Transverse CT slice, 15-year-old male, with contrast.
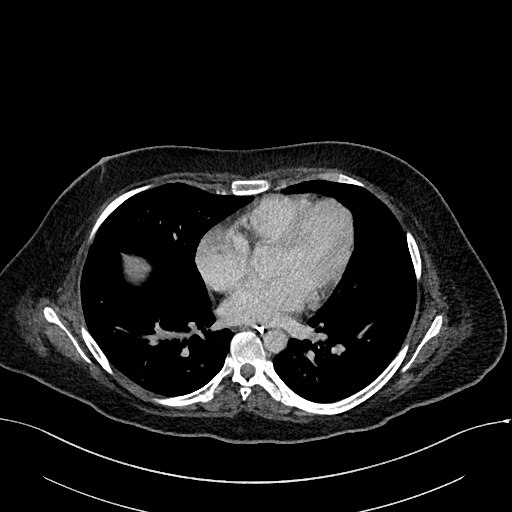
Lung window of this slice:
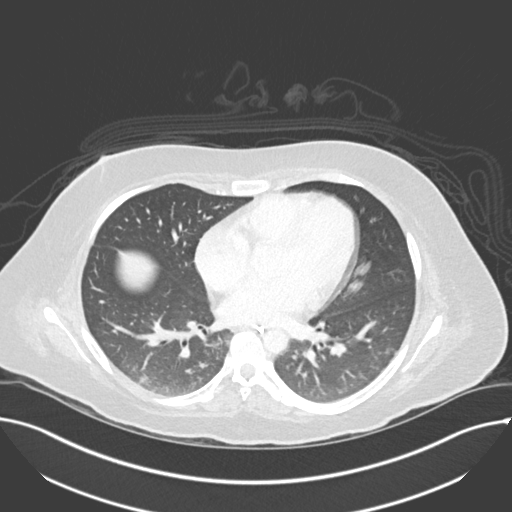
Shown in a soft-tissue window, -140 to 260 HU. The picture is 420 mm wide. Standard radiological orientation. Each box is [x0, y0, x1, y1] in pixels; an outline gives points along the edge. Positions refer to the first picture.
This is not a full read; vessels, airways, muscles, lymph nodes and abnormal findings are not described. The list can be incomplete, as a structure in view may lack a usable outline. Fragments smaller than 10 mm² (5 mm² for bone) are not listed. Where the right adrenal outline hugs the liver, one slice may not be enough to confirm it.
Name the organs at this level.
Right lung, liver, heart, spinal canal, esophagus and left lung.
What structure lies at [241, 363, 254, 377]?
Spinal canal.
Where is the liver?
At [121, 253, 149, 284]; about 4.4 cm² on this slice.
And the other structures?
Right lung: outline 177,182 209,194 246,196 250,200 212,225 200,237 195,248 193,261 207,292 213,322 202,329 195,321 189,321 185,330 177,331 163,328 158,320 153,323 152,333 137,336 146,340 149,346 156,346 163,340 178,340 181,344 193,336 205,341 205,333 224,329 232,333 226,341 228,349 221,368 206,383 187,393 164,395 142,385 145,377 139,381 132,380 106,356 86,323 80,284 88,252 104,221 129,198 with a hole 120,251 140,253 154,264 152,277 141,288 131,288 122,280 119,273 with a hole 115,325 121,326 130,333 117,330 with a hole 186,344 190,354 182,358 179,352; about 142.1 cm² on this slice
Heart: outline 310,193 325,195 351,213 353,245 335,286 306,321 306,332 302,336 293,336 281,327 259,321 234,326 219,324 210,307 210,295 196,262 203,236 258,196; about 112.8 cm² on this slice
Esophagus: [250, 323, 268, 337]; about 1.2 cm² on this slice
Left lung: outline 311,180 360,186 381,201 405,235 415,275 415,308 401,345 373,380 354,393 333,401 313,401 299,395 274,368 274,359 291,340 307,341 319,350 321,343 325,346 331,338 324,331 322,321 316,325 309,321 338,287 355,247 354,216 341,201 315,191 286,192 290,186 with a hole 372,321 373,324 358,340 355,336 with a hole 335,340 346,347 339,356 329,352 328,346 with a hole 310,347 316,354 316,367 303,355; about 106.7 cm² on this slice
Skeleton: outline 47,307 53,310 64,327 64,329 56,323 48,321 46,319 44,315 44,309; outline 69,333 88,359 88,361 77,350 68,334; outline 82,328 88,333 104,355 107,360 110,372 102,366 90,351 83,338; outline 145,186 147,187 130,195 122,201 106,216 96,229 92,232 96,222 103,211 115,199 128,192; outline 242,332 251,332 259,340 264,353 263,358 271,363 275,373 289,389 316,404 339,402 364,389 406,346 407,349 396,370 379,389 363,401 338,413 314,413 294,405 287,405 281,399 273,397 258,383 247,387 250,391 243,399 240,389 245,386 232,380 234,369 227,364 224,370 229,371 214,388 210,399 185,405 168,405 159,401 184,396 206,385 224,367 226,359 232,356 232,340 with a hole 246,362 255,367 255,374 247,382 240,375 240,366; [232, 180, 268, 194]; [339, 175, 362, 185]; outline 438,316 441,317 439,330 435,335 430,337 421,346 410,364 403,370 403,368 411,360 432,323; outline 408,234 413,238 419,253 421,269 418,277 408,246
Outer skin contour: outline 329,140 369,146 400,158 437,189 453,213 493,281 507,322 507,339 501,356 476,383 444,399 414,407 366,431 300,443 228,443 209,437 176,437 115,421 27,375 0,366 1,268 28,241 56,199 99,160 121,152 166,144 253,150